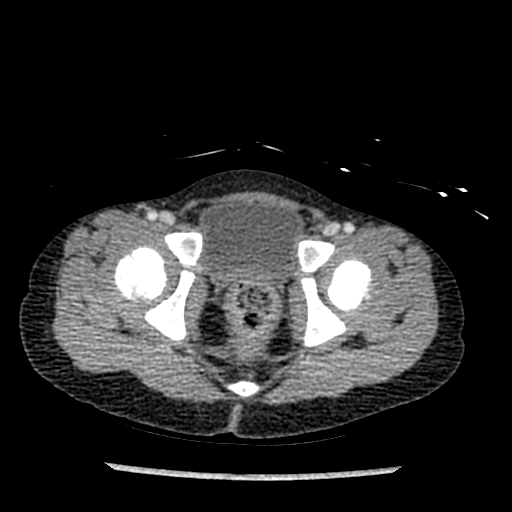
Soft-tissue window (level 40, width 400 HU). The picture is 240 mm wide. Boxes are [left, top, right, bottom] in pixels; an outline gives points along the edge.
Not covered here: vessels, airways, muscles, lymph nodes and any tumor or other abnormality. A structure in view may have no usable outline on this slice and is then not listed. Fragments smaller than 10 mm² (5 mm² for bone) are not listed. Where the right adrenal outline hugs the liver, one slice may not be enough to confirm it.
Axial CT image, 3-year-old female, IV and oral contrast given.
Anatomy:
- Urinary bladder: outline 250,202 282,204 295,210 302,225 296,244 295,274 282,275 255,262 235,262 211,269 202,265 202,212 208,208
- Rectum: outline 248,273 262,274 273,280 283,298 283,312 279,323 264,349 255,356 245,356 235,351 220,304 223,285 235,276
- Right femoral head: outline 138,248 147,248 158,253 164,268 163,287 153,297 143,300 137,300 124,294 115,281 115,271 119,262 127,254
- Left femoral head: outline 349,260 356,260 367,266 371,283 371,293 367,300 360,306 352,309 345,309 338,307 332,301 328,289 337,268
- Other bones: outline 184,270 191,272 194,275 194,278 189,287 184,303 183,319 185,335 183,338 175,340 151,325 144,317 148,311 174,293 179,284 181,272; outline 183,232 195,232 201,236 201,250 194,265 185,266 182,264 179,258 169,248 165,240 165,237 168,234; [229, 381, 257, 395]; outline 305,240 324,242 331,244 334,247 333,251 325,262 313,271 309,272 302,270 302,265 300,263 300,258 298,255 299,244; outline 303,278 312,278 314,280 318,299 343,322 345,326 345,330 343,332 317,345 307,346 304,340 308,321 308,308 301,281
- Skin surface: outline 233,169 264,170 286,176 341,204 389,221 431,247 453,275 463,308 461,359 447,381 425,397 340,427 294,437 256,440 194,436 157,429 96,409 45,380 24,351 19,332 19,311 33,264 47,243 72,222 101,208 164,196 211,174